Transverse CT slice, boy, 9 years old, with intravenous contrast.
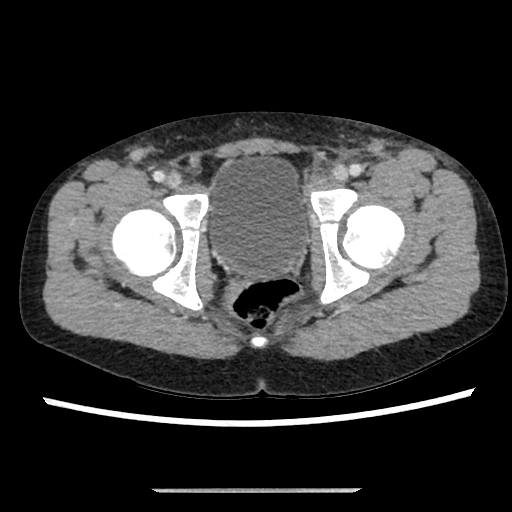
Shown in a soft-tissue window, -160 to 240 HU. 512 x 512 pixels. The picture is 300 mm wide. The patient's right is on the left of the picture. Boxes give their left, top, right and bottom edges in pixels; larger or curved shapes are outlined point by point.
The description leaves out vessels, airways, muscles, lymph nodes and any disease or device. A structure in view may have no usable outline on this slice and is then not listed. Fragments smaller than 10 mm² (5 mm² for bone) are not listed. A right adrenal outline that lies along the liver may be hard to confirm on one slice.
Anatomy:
Upper right femur: outline (139, 209) (149, 209) (161, 214) (175, 230) (176, 253) (173, 260) (161, 271) (148, 276) (138, 276) (128, 271) (116, 257) (112, 248) (112, 234) (117, 223) (125, 214). Bladder: outline (256, 156) (283, 158) (298, 174) (297, 192) (305, 221) (307, 246) (290, 270) (275, 276) (242, 274) (226, 263) (211, 245) (212, 198) (220, 171) (232, 160). Rectum at outline (282, 276) (295, 277) (304, 288) (304, 296) (291, 303) (267, 331) (254, 331) (234, 320) (224, 310) (224, 289) (231, 282) (248, 278). The upper left femur is at outline (367, 205) (379, 205) (392, 210) (403, 225) (404, 237) (401, 246) (393, 259) (386, 266) (380, 268) (365, 267) (357, 263) (347, 254) (342, 244) (349, 216) (358, 208). The remaining bones are at outline (186, 194) (205, 194) (208, 200) (207, 210) (197, 229) (199, 238) (195, 264) (195, 285) (201, 307) (195, 310) (156, 291) (152, 285) (155, 280) (178, 263) (183, 249) (182, 228) (163, 201) (173, 195); left=252, top=337, right=266, bottom=345; outline (339, 188) (351, 190) (356, 194) (357, 197) (337, 221) (333, 219) (326, 219) (322, 222) (324, 224) (336, 223) (338, 225) (336, 243) (339, 254) (354, 267) (367, 272) (369, 277) (368, 281) (364, 285) (336, 300) (323, 303) (321, 300) (321, 295) (326, 283) (325, 258) (320, 233) (320, 226) (323, 223) (320, 221) (312, 206) (311, 194) (312, 192) (316, 191) (327, 191). The body surface (skin) is at outline (259, 110) (318, 114) (376, 124) (422, 140) (458, 161) (479, 183) (491, 204) (510, 273) (510, 294) (493, 327) (475, 343) (414, 375) (368, 391) (320, 399) (268, 395) (243, 399) (198, 399) (171, 395) (106, 375) (37, 343) (22, 321) (18, 287) (28, 224) (47, 187) (81, 159) (155, 126) (195, 116).